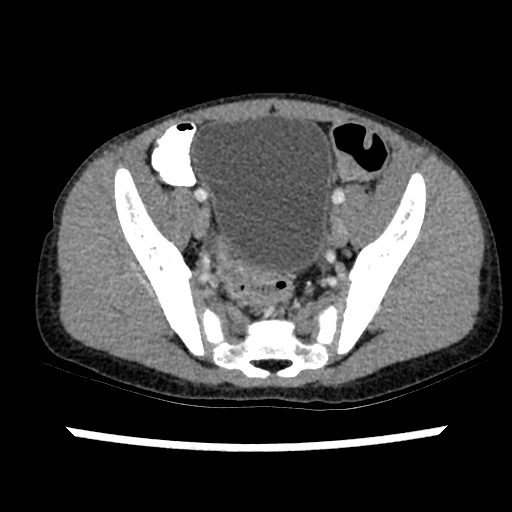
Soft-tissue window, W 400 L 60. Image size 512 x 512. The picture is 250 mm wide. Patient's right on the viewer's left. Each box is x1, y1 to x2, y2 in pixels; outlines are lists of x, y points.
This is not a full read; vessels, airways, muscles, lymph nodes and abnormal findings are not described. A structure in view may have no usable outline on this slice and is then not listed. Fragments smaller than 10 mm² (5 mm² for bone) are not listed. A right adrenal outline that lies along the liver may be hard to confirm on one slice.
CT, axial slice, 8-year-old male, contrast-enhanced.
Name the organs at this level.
Small intestine, urinary bladder, large intestine and rectum.
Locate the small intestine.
At x1=150 y1=120 x2=196 y2=186; 5.5 cm².
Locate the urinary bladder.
Outline [258, 116, 309, 121, 323, 132, 329, 145, 331, 171, 325, 244, 314, 263, 300, 271, 274, 269, 236, 254, 220, 234, 213, 198, 201, 183, 192, 163, 192, 143, 199, 129, 212, 122, 239, 123]; 41.0 cm².
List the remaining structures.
Large intestine: outline [216, 235, 240, 259, 268, 270, 283, 272, 282, 275, 269, 279, 253, 279, 249, 283, 251, 292, 258, 302, 265, 307, 263, 313, 256, 313, 243, 308, 226, 293, 216, 269]; outline [352, 120, 361, 122, 373, 129, 387, 145, 389, 151, 388, 162, 383, 172, 376, 178, 344, 182, 338, 175, 329, 133, 335, 124]; 12.1 cm²
Rectum: x1=251 y1=276 x2=295 y2=305; 2.3 cm²
Bones: outline [120, 168, 129, 172, 156, 229, 177, 248, 191, 272, 188, 282, 204, 351, 202, 355, 193, 353, 170, 325, 148, 277, 125, 238, 114, 193, 115, 175]; outline [330, 306, 337, 311, 337, 318, 332, 340, 322, 345, 328, 355, 326, 362, 315, 369, 302, 369, 292, 377, 278, 375, 279, 371, 293, 363, 286, 358, 252, 359, 249, 362, 254, 367, 268, 372, 265, 377, 249, 377, 239, 369, 229, 369, 217, 364, 213, 355, 217, 344, 209, 341, 204, 331, 203, 314, 208, 309, 219, 320, 223, 341, 231, 346, 243, 343, 249, 335, 248, 327, 264, 320, 290, 322, 293, 325, 291, 334, 300, 343, 311, 346, 318, 342, 319, 317]; outline [415, 173, 423, 178, 426, 192, 424, 216, 418, 236, 394, 274, 378, 309, 359, 337, 346, 352, 338, 353, 343, 313, 351, 283, 349, 274, 359, 253, 389, 225]
Skin surface: outline [259, 92, 305, 93, 345, 102, 410, 128, 453, 159, 475, 188, 485, 208, 498, 252, 502, 316, 497, 335, 486, 351, 459, 367, 394, 393, 351, 403, 320, 404, 200, 401, 161, 395, 98, 375, 58, 357, 47, 347, 36, 321, 36, 277, 56, 201, 74, 171, 99, 145, 128, 128, 205, 100]